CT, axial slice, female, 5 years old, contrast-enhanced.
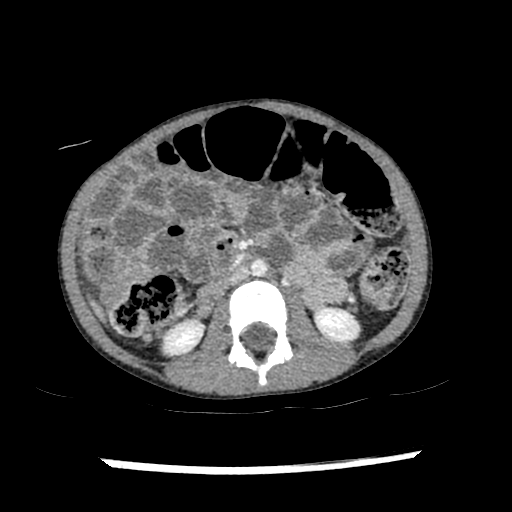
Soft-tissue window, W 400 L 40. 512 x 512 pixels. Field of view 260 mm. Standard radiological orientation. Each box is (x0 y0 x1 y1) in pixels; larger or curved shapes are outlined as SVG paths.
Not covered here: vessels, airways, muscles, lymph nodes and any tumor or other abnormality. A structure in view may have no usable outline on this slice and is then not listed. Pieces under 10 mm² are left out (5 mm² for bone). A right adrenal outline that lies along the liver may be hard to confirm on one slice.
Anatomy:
[{"structure": "liver", "location": ["(90 301 104 320)"]},
{"structure": "duodenum", "location": ["(198 275 229 302)"]},
{"structure": "small bowel", "location": ["outline M194 122L200 125L205 160L216 172L234 180L277 190L292 185L313 186L325 193L356 229L373 239L371 251L353 273L350 292L345 300L308 307L295 286L266 258H248L256 242L246 235L240 238L228 267L201 283L191 281L176 269L161 270L136 279L125 274L108 219L100 215L84 219L83 214L95 194L124 162L162 137Z"]},
{"structure": "large bowel", "location": ["outline M91 219L105 220L109 226L119 269L126 279L139 282L156 274H165L177 282L187 310L160 337L143 341L138 337L122 336L111 325L104 311L102 294L89 281L83 264V232Z", "outline M238 104H252L284 115L304 116L358 141L376 157L391 178L403 208L402 228L389 237L360 228L347 217L322 184L308 173L276 183L268 180L251 182L215 168L204 148V122L215 112Z", "outline M384 246H396L404 249L411 260L410 274L403 296L400 302L390 309H381L368 303L362 298L359 289L360 275L364 265L377 248Z"]},
{"structure": "right kidney", "location": ["(161 319 204 356)"]},
{"structure": "left kidney", "location": ["(313 307 360 341)"]},
{"structure": "bone", "location": ["outline M256 280L271 284L282 296L286 314L285 336L292 353L289 359L274 364L265 372L266 382L264 384L259 382V374L256 369L239 367L228 359L233 345V334L229 324L231 296L240 286Z with a hole M259 320L271 326L278 336L275 349L268 356L267 362L258 367L245 353L237 337L246 325Z"]},
{"structure": "body surface (skin)", "location": ["outline M252 99H275L306 106L347 125L385 152L408 180L423 211L431 245V283L423 311L402 342L382 358L340 381L293 394L235 400L195 398L164 389L125 371L102 356L85 339L70 315L60 285L57 264L59 234L66 211L79 187L95 169L134 139L192 110Z"]}]